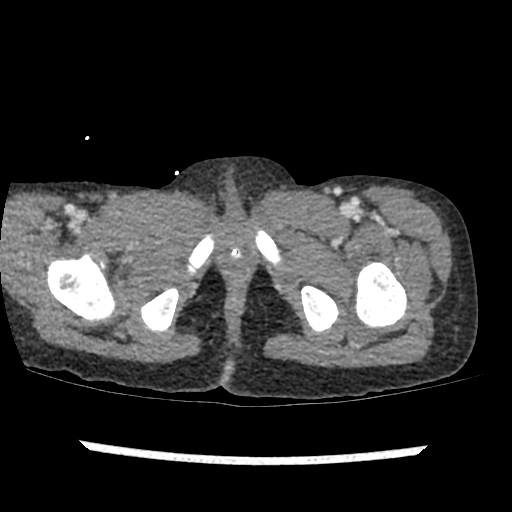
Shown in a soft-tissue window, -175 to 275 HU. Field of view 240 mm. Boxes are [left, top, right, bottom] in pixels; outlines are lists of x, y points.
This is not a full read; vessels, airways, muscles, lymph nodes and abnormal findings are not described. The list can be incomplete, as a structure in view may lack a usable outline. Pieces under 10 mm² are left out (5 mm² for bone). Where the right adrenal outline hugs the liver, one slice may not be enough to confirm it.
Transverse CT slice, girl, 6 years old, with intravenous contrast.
Anatomy:
[{"structure": "right proximal femur", "location": ["outline 86,254 98,267 100,262 103,262 105,267 99,269 115,303 113,312 100,320 90,320 74,312 59,301 48,286 47,271 52,262 77,260"]},
{"structure": "left proximal femur", "location": ["outline 374,262 381,263 388,268 406,294 404,311 394,322 383,326 370,326 362,321 357,314 358,275 364,267"]},
{"structure": "other bones", "location": ["outline 171,288 176,289 178,293 178,299 176,302 172,320 166,329 161,331 152,330 146,325 142,319 141,308 149,301 151,301 167,289", "outline 208,235 213,241 212,250 205,261 199,267 195,268 193,272 191,272 188,268 188,266 191,264 189,258 195,247", "outline 260,230 265,232 273,240 275,244 279,256 279,260 276,263 270,261 259,250 256,245 256,236", "outline 305,286 311,286 320,290 330,297 335,303 338,310 338,314 336,319 328,328 321,331 316,331 309,324 301,302 301,290"]},
{"structure": "outer skin contour", "location": ["outline 231,156 271,160 307,183 351,175 384,176 427,186 449,200 467,230 477,291 476,334 462,366 436,381 360,397 268,399 220,391 192,394 149,391 90,381 31,365 20,352 1,302 1,208 11,191 25,183 52,181 89,181 160,189 178,173 198,162"]}]